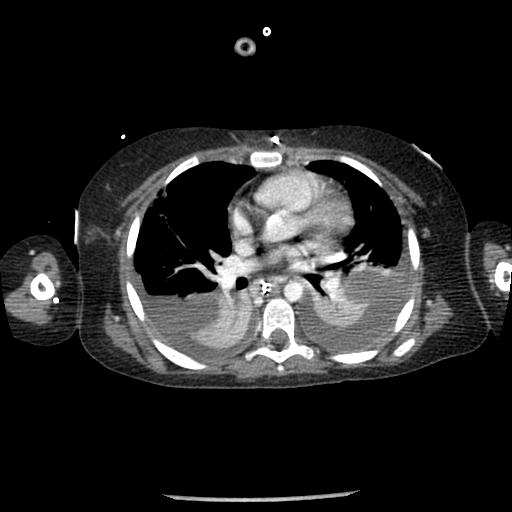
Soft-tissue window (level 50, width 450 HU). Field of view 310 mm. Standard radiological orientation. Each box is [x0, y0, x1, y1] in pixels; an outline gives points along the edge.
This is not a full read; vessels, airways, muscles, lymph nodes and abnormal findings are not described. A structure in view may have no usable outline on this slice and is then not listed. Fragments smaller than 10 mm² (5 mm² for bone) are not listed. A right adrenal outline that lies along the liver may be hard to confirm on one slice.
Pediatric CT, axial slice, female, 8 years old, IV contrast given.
On this slice:
The spinal canal is at [270, 328, 288, 345]. Right lung: outline 206,162 248,166 254,172 227,204 231,250 222,255 209,248 207,252 213,262 212,269 197,259 174,269 177,272 195,268 215,284 212,289 183,295 151,293 134,265 136,243 144,217 154,201 167,194 167,186 176,177; 36.0 cm². Left lung: outline 319,160 345,164 365,175 386,193 399,216 401,226 401,250 394,264 370,261 366,254 359,255 356,249 350,250 346,247 346,240 355,225 352,203 347,190 340,182 310,168 312,162; 16.2 cm². The heart is at outline 291,168 326,177 345,191 352,210 349,233 336,250 305,265 255,269 240,258 233,245 228,223 230,208 252,184; 36.3 cm². The esophagus is at outline 264,277 271,279 275,283 276,289 275,293 272,296 263,296 255,290 256,282; 1.3 cm². Bones at outline 41,273 45,274 48,277 54,287 53,295 45,300 37,299 30,291 30,284 32,280; outline 137,217 139,219 137,237 133,251 130,255 128,255 126,248 127,238 131,225; outline 128,283 135,290 141,303 143,311 142,320 138,317 130,303 127,292; outline 154,340 187,356 195,362 203,365 204,367 199,369 192,369 173,362 157,348 154,343; outline 193,157 195,157 198,161 196,164 183,170 166,182 169,175 180,164; outline 278,298 285,300 293,312 294,341 299,346 305,346 310,349 313,353 311,357 308,358 301,354 293,354 281,362 277,362 270,357 258,353 254,354 250,358 246,357 262,347 266,347 271,351 277,352 289,347 290,339 287,332 280,327 275,328 267,338 265,338 262,334 263,319 265,315 264,311 267,304 271,300; outline 254,152 277,152 281,156 281,160 279,163 273,166 255,166 251,162 251,156; outline 373,350 375,350 376,353 372,357 356,363 345,363 338,361 334,358 334,356 340,354; outline 342,157 350,158 365,166 375,175 379,183 359,169 343,161 341,159; [394, 339, 414, 355]; outline 411,299 413,300 411,313 403,326 398,331 395,331 397,317 403,307; outline 410,230 413,232 415,236 419,250 419,261 417,267 415,268 411,260 408,243 408,232; outline 500,262 507,262 510,264 508,290 500,289 494,280 495,270. Skin surface: outline 325,125 374,128 415,145 440,166 472,221 493,221 510,228 510,299 498,328 479,346 408,373 379,379 281,389 190,389 157,385 118,373 97,361 75,339 36,345 15,334 1,298 1,255 18,242 37,235 49,236 68,246 72,242 75,213 84,189 98,170 124,146 149,134 180,127 270,130.